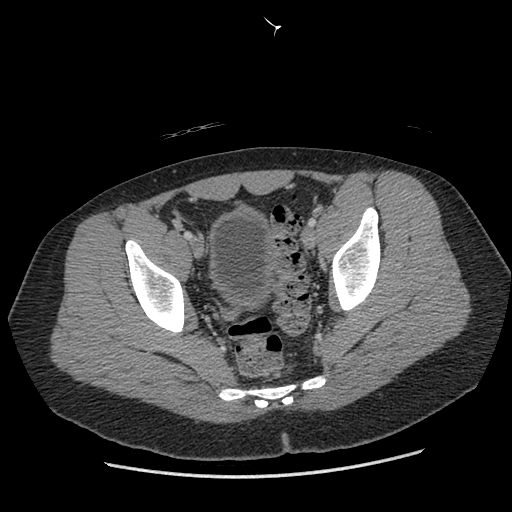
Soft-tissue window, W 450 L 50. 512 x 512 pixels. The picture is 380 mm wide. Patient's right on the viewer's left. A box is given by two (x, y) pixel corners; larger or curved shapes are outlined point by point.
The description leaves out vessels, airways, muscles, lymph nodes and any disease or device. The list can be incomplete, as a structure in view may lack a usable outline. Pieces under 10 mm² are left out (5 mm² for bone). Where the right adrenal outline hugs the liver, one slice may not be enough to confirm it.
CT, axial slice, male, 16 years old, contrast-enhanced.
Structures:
| Organ or tissue | Where |
|---|---|
| Large intestine | outline (294, 195) (300, 199) (306, 216) (302, 243) (313, 281) (313, 306) (309, 324) (302, 333) (293, 336) (280, 332) (255, 332) (230, 338) (227, 333) (230, 322) (264, 314) (272, 305) (276, 287) (276, 243) (269, 211) (280, 200) |
| Urinary bladder | outline (237, 212) (260, 217) (266, 222) (271, 233) (270, 281) (265, 294) (253, 303) (242, 303) (227, 296) (218, 287) (212, 275) (214, 228) (222, 218) |
| Rectum | (234, 333)-(293, 380) |
| Bones | outline (129, 240) (134, 241) (152, 263) (171, 274) (179, 282) (184, 299) (184, 321) (180, 331) (173, 332) (163, 328) (150, 319) (143, 310) (130, 277) (128, 256) (125, 249); outline (290, 385) (293, 385) (295, 387) (284, 395) (274, 398) (262, 397) (260, 395) (246, 393) (241, 397) (231, 400) (225, 400) (219, 395) (223, 390) (227, 389) (241, 390) (247, 392) (249, 390) (278, 388); (255, 400)-(267, 407); (282, 396)-(293, 404); (302, 377)-(325, 389); outline (368, 208) (372, 208) (377, 214) (379, 265) (369, 293) (361, 302) (351, 309) (345, 310) (340, 305) (335, 290) (332, 262) (338, 250) (356, 232) (362, 216) |
| Skin surface | outline (264, 146) (323, 148) (380, 156) (433, 172) (457, 190) (510, 269) (510, 293) (499, 332) (475, 385) (436, 413) (379, 441) (325, 453) (282, 455) (249, 463) (197, 463) (170, 459) (113, 443) (63, 419) (50, 407) (32, 379) (10, 325) (10, 310) (43, 238) (66, 216) (122, 182) (191, 158) |